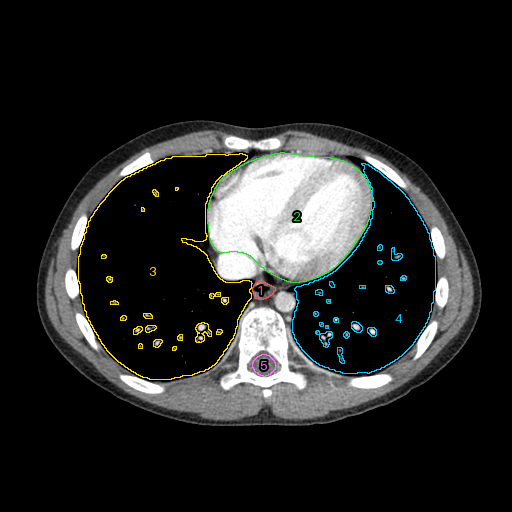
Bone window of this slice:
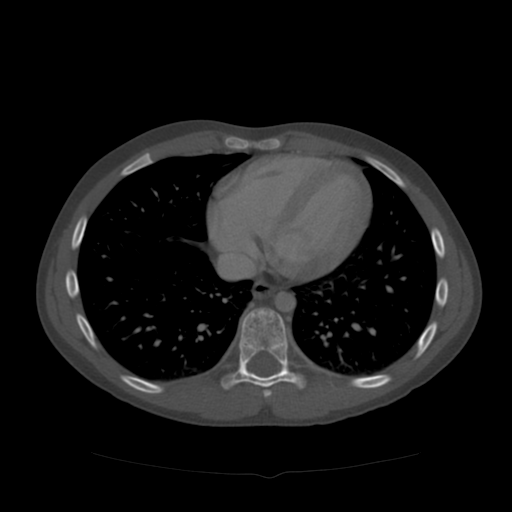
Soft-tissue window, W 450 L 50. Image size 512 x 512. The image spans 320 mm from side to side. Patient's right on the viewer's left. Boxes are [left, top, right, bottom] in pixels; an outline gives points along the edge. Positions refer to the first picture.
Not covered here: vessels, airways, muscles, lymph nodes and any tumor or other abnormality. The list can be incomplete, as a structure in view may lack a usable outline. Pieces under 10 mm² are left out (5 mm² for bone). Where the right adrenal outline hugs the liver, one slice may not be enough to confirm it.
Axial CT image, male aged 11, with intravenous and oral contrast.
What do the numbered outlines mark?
1: esophagus
2: heart
3: right lung
4: left lung
5: spinal canal
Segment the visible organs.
The spinal canal is at [252, 354, 276, 376]. The right lung is at outline 239,153 247,155 247,158 222,175 207,198 206,239 181,239 203,251 224,281 251,281 251,298 237,320 233,338 214,365 192,375 171,379 142,377 106,350 86,316 78,281 78,256 88,221 121,180 160,160 172,156 with a hole 202,322 208,325 211,335 204,331 204,339 197,342 195,328. Left lung at outline 361,163 379,171 398,187 423,221 435,256 435,290 425,326 401,356 369,373 342,373 313,361 296,342 292,332 292,319 298,302 294,288 334,271 356,248 369,226 374,202 372,188 with a hole 393,247 395,254 402,255 397,260 391,258 with a hole 353,321 362,327 359,332 351,327 with a hole 327,331 332,336 326,347 319,335. Heart at outline 280,152 343,160 364,175 371,190 371,210 361,235 335,267 306,281 281,279 242,252 219,252 213,248 209,238 208,203 219,180 248,161. Esophagus at [252, 281, 275, 299]. Skeleton at [65, 270, 78, 297]; outline 82,216 86,218 85,228 79,244 73,249 71,246 72,234 75,225; outline 76,314 80,314 87,321 94,336 94,340 97,346 96,348 90,344 79,328 76,321; outline 123,375 139,378 147,382 156,384 163,389 159,393 147,393 137,390 122,380 120,377; outline 147,152 152,160 150,163 125,175 121,174 122,170 126,166; outline 259,308 271,308 280,314 286,329 287,367 290,372 302,376 305,383 302,388 285,381 279,381 267,387 244,381 240,381 227,389 222,386 223,378 236,372 239,367 242,321 248,313 with a hole 260,349 266,349 281,364 281,369 277,373 261,377 246,369 246,364 250,358; [225, 137, 280, 149]; [263, 390, 271, 397]; [351, 374, 390, 388]; outline 367,156 381,162 393,170 403,181 405,186 403,187 399,185 374,166 366,159; outline 432,322 436,322 437,324 436,331 425,350 418,357 415,358 417,353 418,340 426,328; [431, 228, 445, 257]; [436, 278, 448, 306]. Outer skin contour: outline 191,120 250,128 297,122 332,124 370,136 412,160 445,200 469,243 477,265 481,285 480,308 475,325 461,348 435,374 394,401 344,419 308,425 187,423 128,403 83,375 53,344 38,311 38,270 52,228 77,184 103,157 145,132.